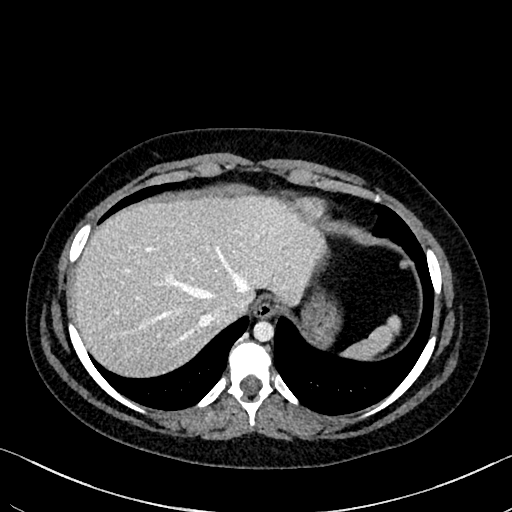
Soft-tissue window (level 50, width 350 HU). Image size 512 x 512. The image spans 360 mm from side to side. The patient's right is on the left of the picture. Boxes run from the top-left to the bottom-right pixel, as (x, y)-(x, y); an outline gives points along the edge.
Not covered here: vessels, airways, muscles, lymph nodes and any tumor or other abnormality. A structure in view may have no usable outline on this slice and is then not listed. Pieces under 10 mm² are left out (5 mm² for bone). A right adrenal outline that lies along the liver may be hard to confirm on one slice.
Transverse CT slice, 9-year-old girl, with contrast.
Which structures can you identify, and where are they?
| Organ or tissue | Where |
|---|---|
| Liver | outline (232, 196) (281, 200) (299, 220) (321, 232) (329, 248) (327, 263) (323, 272) (305, 288) (301, 301) (290, 306) (273, 290) (257, 288) (244, 315) (235, 317) (227, 309) (218, 310) (213, 318) (220, 329) (186, 361) (159, 374) (129, 376) (103, 364) (93, 355) (84, 339) (75, 303) (78, 266) (95, 232) (121, 214) (146, 204) |
| Right lung | outline (241, 318) (246, 319) (247, 326) (231, 344) (218, 379) (198, 401) (186, 407) (160, 409) (135, 401) (111, 385) (99, 370) (102, 368) (116, 376) (132, 380) (157, 378) (169, 374) (193, 360) (223, 330); outline (166, 185) (170, 187) (163, 188) (156, 193) (147, 195) (141, 199) (134, 201) (132, 203) (128, 203) (113, 211) (111, 210) (127, 196) (131, 196) (145, 188) (153, 186) (160, 187) |
| Vertebral canal | outline (249, 375) (253, 375) (261, 381) (260, 389) (252, 394) (246, 393) (240, 387) (241, 381) |
| Esophagus | outline (260, 303) (268, 303) (273, 308) (274, 313) (270, 319) (260, 320) (255, 317) (253, 311) (255, 307) |
| Left lung | outline (377, 205) (388, 208) (405, 223) (425, 257) (433, 290) (427, 340) (407, 374) (384, 397) (354, 411) (321, 413) (292, 392) (276, 366) (274, 339) (280, 319) (287, 320) (310, 348) (342, 360) (370, 364) (399, 354) (414, 339) (422, 321) (424, 288) (416, 262) (388, 235) (374, 234) (378, 221) |
| Heart | outline (299, 196) (314, 196) (324, 199) (327, 202) (327, 208) (325, 213) (317, 223) (306, 223) (288, 207) (288, 202) (293, 198) |
| Stomach | outline (318, 284) (320, 284) (333, 297) (340, 311) (340, 322) (336, 336) (331, 345) (324, 349) (310, 340) (304, 330) (301, 320) (303, 305) (311, 291) |
| Spleen | outline (391, 315) (396, 315) (399, 317) (401, 321) (400, 328) (391, 343) (375, 357) (371, 359) (357, 359) (339, 355) (348, 347) (362, 340) (365, 340) (377, 327) (384, 326) (387, 323) (387, 318); (400, 260)-(408, 268) |
| Bone | outline (85, 226) (89, 226) (89, 233) (87, 239) (79, 255) (72, 261) (69, 255) (72, 242) (77, 233); outline (70, 325) (73, 326) (76, 330) (91, 363) (99, 374) (120, 396) (138, 407) (142, 411) (134, 409) (113, 397) (102, 388) (92, 377) (79, 358) (72, 343) (69, 331); outline (222, 378) (225, 380) (225, 384) (217, 396) (211, 402) (204, 406) (198, 405); outline (243, 343) (253, 343) (260, 346) (269, 357) (270, 362) (267, 371) (269, 373) (269, 386) (272, 390) (261, 401) (255, 411) (253, 424) (250, 424) (250, 416) (246, 409) (236, 397) (228, 391) (232, 385) (230, 356) (233, 350) with a hole (249, 373) (258, 377) (263, 384) (259, 392) (260, 398) (253, 403) (242, 402) (239, 399) (242, 394) (242, 391) (239, 388) (239, 382); outline (276, 376) (279, 376) (294, 396) (296, 399) (295, 403) (291, 402) (278, 390) (275, 385); outline (432, 338) (435, 339) (431, 354) (426, 364) (412, 383) (399, 396) (386, 406) (373, 413) (366, 415) (381, 405) (395, 391) (412, 370) (426, 345); outline (429, 250) (435, 256) (440, 269) (441, 286) (438, 292) (434, 288) (428, 266) (427, 253) |
| Body surface (skin) | outline (200, 128) (308, 130) (354, 138) (397, 160) (450, 214) (469, 243) (483, 277) (489, 307) (489, 334) (483, 360) (471, 387) (435, 427) (409, 443) (332, 465) (291, 469) (217, 467) (164, 457) (110, 439) (76, 418) (51, 393) (30, 355) (25, 325) (30, 274) (48, 230) (69, 200) (119, 154) (156, 136) |